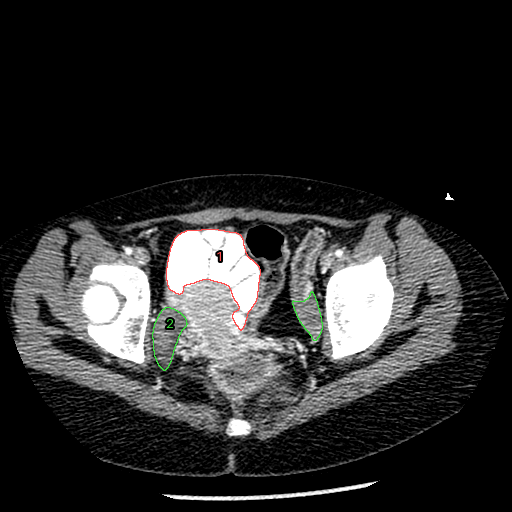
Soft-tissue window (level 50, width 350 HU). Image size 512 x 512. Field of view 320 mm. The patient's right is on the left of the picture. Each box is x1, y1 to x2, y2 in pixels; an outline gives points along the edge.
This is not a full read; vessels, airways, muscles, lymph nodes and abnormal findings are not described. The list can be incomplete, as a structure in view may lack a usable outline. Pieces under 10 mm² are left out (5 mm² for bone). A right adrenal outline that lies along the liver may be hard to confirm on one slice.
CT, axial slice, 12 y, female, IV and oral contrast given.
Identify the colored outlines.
1: small intestine
2: gonads (ovaries)
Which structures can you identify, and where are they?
The small intestine is at outline [201, 229, 240, 234, 247, 255, 259, 266, 257, 298, 241, 330, 232, 318, 233, 312, 239, 307, 227, 285, 203, 279, 185, 285, 180, 294, 168, 288, 166, 267, 174, 238, 186, 230]. Large intestine at outline [256, 222, 266, 223, 281, 230, 287, 237, 287, 246, 290, 252, 284, 267, 285, 280, 283, 286, 267, 311, 261, 316, 253, 315, 251, 311, 259, 298, 263, 265, 251, 255, 244, 242, 245, 231]; outline [312, 229, 319, 230, 323, 234, 325, 240, 316, 260, 315, 269, 306, 283, 301, 296, 298, 299, 293, 299, 291, 297, 289, 288, 289, 270, 292, 254, 296, 251, 305, 235]. Rectum: outline [247, 353, 257, 353, 271, 359, 279, 370, 279, 373, 269, 384, 246, 400, 239, 402, 229, 397, 214, 382, 208, 372, 208, 366, 211, 362, 234, 359]. Uterus and cervix at outline [203, 281, 215, 282, 228, 289, 237, 306, 230, 313, 232, 322, 240, 332, 266, 340, 268, 342, 266, 349, 217, 360, 204, 355, 199, 334, 189, 326, 187, 317, 182, 312, 168, 304, 165, 296, 166, 288, 181, 296, 186, 286]. The gonads (ovaries) are at outline [165, 307, 170, 307, 180, 312, 185, 317, 187, 324, 178, 337, 168, 367, 163, 370, 158, 365, 154, 356, 152, 332, 154, 323, 159, 313]; outline [311, 291, 313, 292, 317, 301, 322, 322, 321, 332, 316, 340, 312, 339, 309, 333, 301, 324, 292, 304, 293, 300, 303, 301, 306, 299]. The right femoral head is at outline [95, 283, 102, 283, 111, 286, 114, 289, 119, 301, 119, 309, 117, 313, 110, 320, 104, 323, 96, 323, 91, 321, 84, 315, 80, 308, 80, 299, 83, 292, 88, 286]. Other bones: outline [98, 265, 134, 266, 141, 270, 147, 278, 149, 309, 143, 339, 144, 357, 140, 363, 107, 351, 88, 333, 88, 331, 97, 332, 112, 327, 120, 319, 126, 302, 122, 289, 112, 278, 92, 273, 92, 270]; x1=230 y1=420 x2=249 y2=435; outline [378, 256, 385, 265, 385, 278, 391, 287, 388, 316, 380, 334, 370, 345, 355, 353, 335, 358, 332, 355, 326, 315, 327, 284, 337, 271, 351, 265, 365, 264]. Outer skin contour: outline [214, 174, 279, 174, 356, 188, 394, 202, 451, 230, 469, 243, 496, 274, 507, 302, 491, 354, 463, 404, 441, 423, 390, 449, 338, 467, 285, 477, 190, 478, 145, 473, 113, 465, 87, 447, 48, 404, 18, 350, 1, 297, 1, 242, 26, 228, 100, 200, 171, 180].